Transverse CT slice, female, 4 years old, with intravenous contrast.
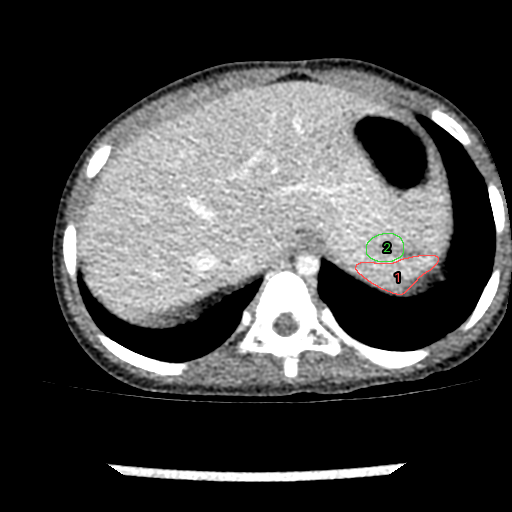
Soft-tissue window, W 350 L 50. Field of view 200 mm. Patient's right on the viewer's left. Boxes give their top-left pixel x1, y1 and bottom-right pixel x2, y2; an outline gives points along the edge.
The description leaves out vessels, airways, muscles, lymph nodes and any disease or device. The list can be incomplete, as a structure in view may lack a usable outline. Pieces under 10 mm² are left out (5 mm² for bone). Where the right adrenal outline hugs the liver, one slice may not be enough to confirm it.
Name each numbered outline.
1: spleen
2: stomach
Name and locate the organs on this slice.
- Liver: outline [294, 81, 338, 88, 391, 112, 359, 114, 349, 125, 349, 136, 379, 181, 396, 196, 419, 201, 435, 182, 444, 184, 450, 208, 450, 231, 443, 251, 409, 252, 398, 233, 381, 231, 365, 241, 362, 259, 346, 263, 317, 229, 300, 228, 295, 232, 290, 248, 273, 264, 209, 293, 152, 325, 130, 323, 104, 306, 84, 276, 80, 236, 90, 198, 112, 159, 142, 133, 190, 110, 242, 90]; about 81.1 cm² on this slice
- Right lung: outline [254, 283, 258, 285, 257, 288, 241, 310, 233, 330, 206, 353, 182, 361, 159, 359, 139, 353, 107, 335, 94, 320, 84, 295, 85, 291, 104, 312, 128, 326, 143, 330, 171, 330, 197, 322, 225, 298]; about 7.4 cm² on this slice
- Spinal canal: x1=274 y1=313 x2=297 y2=335
- Esophagus: x1=295 y1=230 x2=320 y2=246
- Left lung: outline [421, 117, 444, 130, 461, 145, 483, 180, 493, 219, 493, 260, 473, 308, 456, 327, 414, 349, 385, 349, 357, 339, 340, 324, 318, 290, 320, 270, 328, 262, 373, 292, 405, 300, 429, 294, 449, 281, 456, 269, 452, 256, 458, 230, 454, 196, 442, 153, 422, 124]; about 19.8 cm² on this slice
- Large intestine: outline [363, 115, 403, 120, 419, 134, 429, 154, 431, 166, 430, 186, 421, 199, 411, 199, 393, 192, 364, 157, 350, 130, 352, 123]; about 7.1 cm² on this slice
- Spleen: outline [418, 255, 435, 255, 438, 257, 438, 261, 402, 294, 392, 293, 378, 287, 364, 278, 355, 269, 356, 264, 360, 262, 392, 263, 403, 258]; about 3.0 cm² on this slice
- Stomach: outline [382, 233, 393, 233, 401, 238, 403, 242, 403, 253, 400, 257, 392, 261, 377, 261, 370, 258, 366, 254, 367, 242, 372, 237]; about 1.4 cm² on this slice
- Skeleton: x1=63 y1=225 x2=76 y2=274; x1=87 y1=146 x2=110 y2=177; outline [100, 336, 103, 336, 124, 348, 144, 357, 159, 362, 169, 364, 183, 364, 185, 366, 178, 374, 157, 374, 155, 372, 135, 366, 119, 358, 102, 343, 99, 337]; outline [284, 271, 295, 274, 305, 284, 316, 310, 318, 323, 338, 341, 340, 348, 334, 355, 318, 350, 302, 350, 296, 356, 296, 374, 291, 377, 284, 372, 286, 359, 283, 356, 247, 349, 243, 351, 240, 347, 256, 320, 256, 308, 268, 281, 267, 277] with a hole [286, 311, 293, 314, 300, 326, 295, 333, 283, 337, 271, 326, 273, 320]; outline [325, 309, 330, 312, 336, 324, 345, 334, 352, 340, 364, 346, 390, 352, 424, 351, 426, 352, 426, 354, 418, 361, 410, 365, 398, 368, 390, 368, 375, 363, 362, 354, 353, 345, 346, 343, 323, 321, 321, 316, 323, 310]; x1=432 y1=110 x2=469 y2=144; outline [496, 271, 499, 275, 498, 284, 490, 304, 480, 318, 471, 326, 466, 328, 466, 325, 470, 320, 485, 287, 492, 275]; x1=488 y1=185 x2=504 y2=231
- Outer skin contour: outline [313, 58, 354, 59, 391, 70, 433, 90, 469, 121, 483, 145, 497, 189, 510, 207, 507, 211, 511, 272, 506, 302, 510, 302, 510, 306, 488, 339, 466, 360, 435, 375, 407, 383, 334, 395, 217, 397, 158, 393, 119, 381, 98, 365, 75, 337, 62, 311, 54, 282, 54, 226, 62, 192, 74, 164, 107, 123, 170, 82, 231, 62]